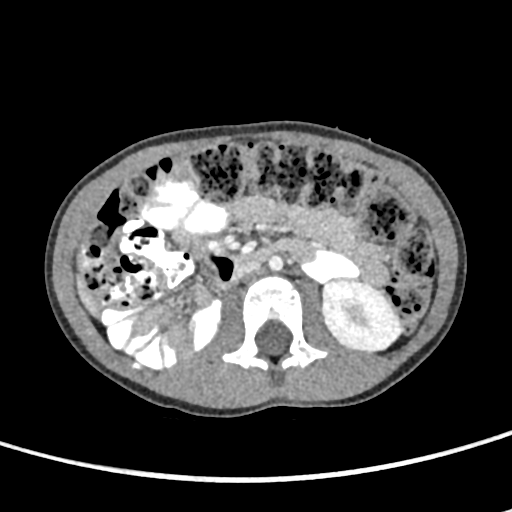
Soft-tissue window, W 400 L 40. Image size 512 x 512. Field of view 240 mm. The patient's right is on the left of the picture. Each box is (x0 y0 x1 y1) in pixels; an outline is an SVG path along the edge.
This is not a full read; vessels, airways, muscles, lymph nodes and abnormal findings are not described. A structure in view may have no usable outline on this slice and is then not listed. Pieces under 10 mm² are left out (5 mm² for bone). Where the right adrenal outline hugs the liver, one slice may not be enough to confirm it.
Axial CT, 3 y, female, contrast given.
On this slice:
The liver is at (75 274 96 312). Large intestine: outline M167 156L174 160L171 176L149 190L139 214L166 232L180 228L187 232L206 233L204 242L207 250L193 274L163 297L128 309L106 306L98 319L94 316L98 310L97 302L88 292L77 268L78 246L108 193L125 178Z; outline M248 139L304 144L365 162L383 172L417 209L431 236L435 277L428 305L411 334L404 333L399 314L381 290L391 281L393 256L373 240L359 218L327 201L322 208H310L274 196H259L216 205L200 195L198 177L187 156L219 143Z. Small intestine at outline M196 280L205 283L219 295L223 307L221 329L202 350L176 367L157 371L110 345L102 320V312L106 308L128 311L167 303L180 316H187L194 307L193 283Z; outline M180 153L185 154V161L197 180L199 197L213 206L270 197L316 211H322L328 204L358 220L371 241L391 256L389 280L379 288L356 278H334L320 284L301 267L315 258L317 250L326 251L328 247L303 237L293 225L231 223L221 238L211 239L207 231L187 230L181 226L167 230L148 220L141 212L144 202L157 185L172 179L175 156Z. Duodenum at outline M289 237L301 239L311 245L315 250L312 259L305 263H301L290 254L280 251L274 252L264 261L255 259L245 261L235 268L233 272V284L226 288H221L217 285L212 274L204 264L205 256L211 251L217 254L243 256L257 252L278 240Z. Left kidney at outline M333 280H356L366 283L386 299L401 322L399 333L387 347L376 351L356 350L343 345L330 333L324 321L322 296L324 286Z. The bones are at outline M267 277L285 280L288 282L287 285H291L299 295L303 338L312 348L326 352L324 357L315 358L303 367L298 364L284 368L282 362L293 355L290 352L293 334L278 318L267 319L254 336L257 348L254 357L263 360L267 364L266 369L256 365L245 368L238 363L223 359L225 354L235 352L244 342L243 311L248 289Z. The skin surface is at outline M278 120L316 123L356 134L413 159L434 178L457 216L465 243V284L456 315L440 343L416 368L385 391L361 403L340 407H282L236 417H204L146 401L89 364L62 331L50 305L44 272L46 244L54 217L71 189L88 172L136 142L175 130Z.